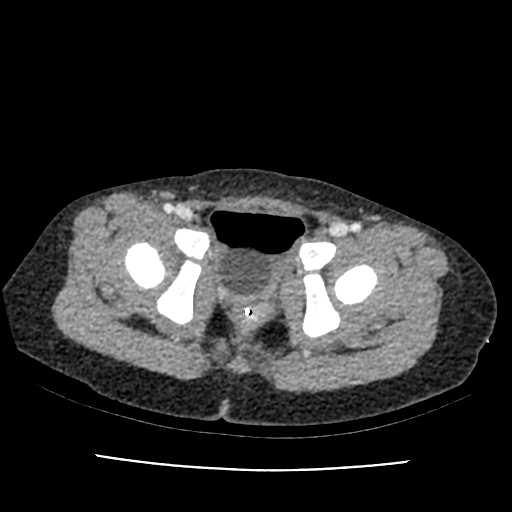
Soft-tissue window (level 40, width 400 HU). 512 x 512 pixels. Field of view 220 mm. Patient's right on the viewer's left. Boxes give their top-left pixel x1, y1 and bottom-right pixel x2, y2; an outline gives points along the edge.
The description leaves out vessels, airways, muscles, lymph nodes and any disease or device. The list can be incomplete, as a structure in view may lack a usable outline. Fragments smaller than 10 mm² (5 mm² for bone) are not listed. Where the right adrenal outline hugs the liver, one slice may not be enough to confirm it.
Axial CT image, 3-year-old male, IV contrast given.
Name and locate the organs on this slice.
The small intestine is at outline [219, 207, 280, 211, 298, 216, 306, 222, 307, 234, 268, 298, 265, 296, 272, 285, 274, 272, 272, 262, 266, 254, 255, 247, 245, 245, 229, 246, 215, 252, 208, 218, 210, 213]. The urinary bladder is at x1=216 y1=247 x2=272 y2=300. Rectum: x1=230 y1=302 x2=274 y2=338. The bones are at x1=125 y1=243 x2=164 y2=288; outline [187, 260, 197, 264, 201, 269, 193, 291, 192, 317, 189, 321, 181, 324, 160, 313, 157, 309, 157, 301, 172, 284]; x1=174 y1=229 x2=209 y2=259; x1=299 y1=242 x2=335 y2=270; x1=303 y1=274 x2=340 y2=337; x1=334 y1=265 x2=376 y2=304. Skin surface: outline [228, 168, 268, 170, 339, 186, 423, 222, 463, 247, 485, 272, 496, 304, 493, 328, 467, 377, 437, 397, 377, 417, 314, 427, 253, 427, 186, 420, 129, 407, 47, 367, 20, 347, 2, 304, 2, 289, 45, 227, 63, 208, 87, 194, 112, 186].